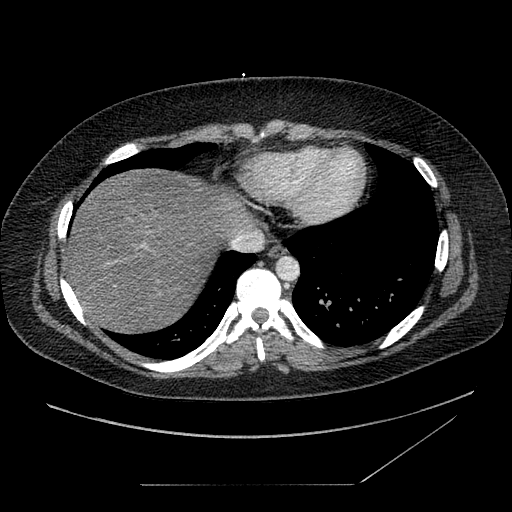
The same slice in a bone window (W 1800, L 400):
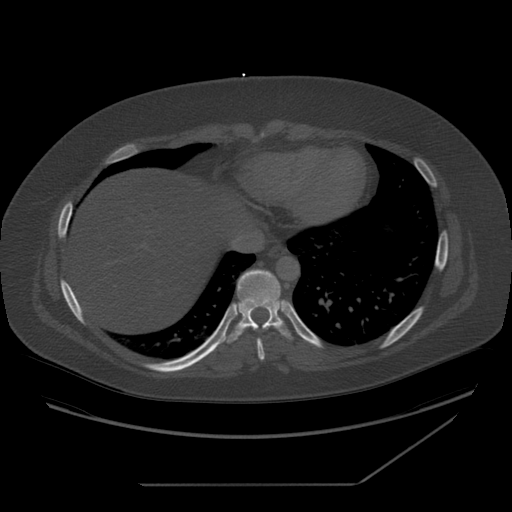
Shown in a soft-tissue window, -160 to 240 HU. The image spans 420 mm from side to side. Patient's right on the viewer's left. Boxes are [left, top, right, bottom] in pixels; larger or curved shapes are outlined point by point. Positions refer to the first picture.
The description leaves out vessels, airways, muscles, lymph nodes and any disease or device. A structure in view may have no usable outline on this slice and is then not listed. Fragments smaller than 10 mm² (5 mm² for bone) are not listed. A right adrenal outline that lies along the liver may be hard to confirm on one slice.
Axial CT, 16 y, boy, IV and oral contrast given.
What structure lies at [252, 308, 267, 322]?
Vertebral canal.
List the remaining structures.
- Right lung: outline 196,142 210,143 211,146 209,149 197,154 175,169 167,169 163,167 136,167 120,171 106,177 98,183 94,183 95,178 104,168 140,152 157,148 179,148; outline 231,250 253,254 255,260 235,280 233,296 216,327 195,348 179,357 163,359 133,351 111,337 112,333 133,335 156,332 177,322 195,303 220,258; area 43.3 cm²
- Left lung: outline 368,144 407,160 429,187 437,219 435,256 421,296 400,321 365,343 336,345 318,336 294,307 292,293 300,277 300,263 289,250 288,240 306,228 332,222 369,202 376,192 379,175 366,149 with a hole 321,297 332,301 327,310 317,302; area 124.6 cm²
- Heart: outline 318,140 360,144 375,165 375,189 366,202 348,213 304,227 291,236 284,235 239,190 235,176 237,158 245,149 263,142; area 69.1 cm²
- Esophagus: [270, 246, 283, 257]
- Liver: outline 142,168 173,170 223,188 241,202 254,228 223,246 197,297 178,320 153,331 122,333 100,327 86,315 67,276 66,252 73,220 87,195 116,174; area 147.3 cm²
- Bone: [58, 202, 71, 237]; outline 62,280 69,285 81,308 81,316 83,319 82,321 76,317 64,297 60,283; outline 128,144 132,144 135,147 136,151 134,153 116,161 109,163 107,162 107,160 115,151; outline 256,269 266,270 275,277 279,283 279,298 291,305 300,320 317,337 319,346 299,335 290,319 281,310 277,314 290,337 283,335 273,326 263,328 262,325 269,314 264,307 258,306 251,312 251,318 257,324 257,328 246,327 234,340 223,341 190,366 177,371 157,371 148,367 148,364 181,358 198,348 216,330 228,308 240,300 237,290 240,277 245,272; [256, 339, 264, 359]; outline 418,308 421,309 421,314 415,323 403,335 392,343 383,347 382,345 392,329; outline 417,158 422,160 431,171 436,182 435,185 430,184 419,171 414,163 414,161; [435, 232, 447, 269]
- Body surface (skin): outline 241,76 321,76 384,88 432,110 476,148 499,183 510,220 510,290 501,324 492,337 460,355 388,383 338,395 264,403 169,401 131,395 39,355 18,337 10,324 1,290 1,221 19,187 41,158 71,129 113,104 172,86